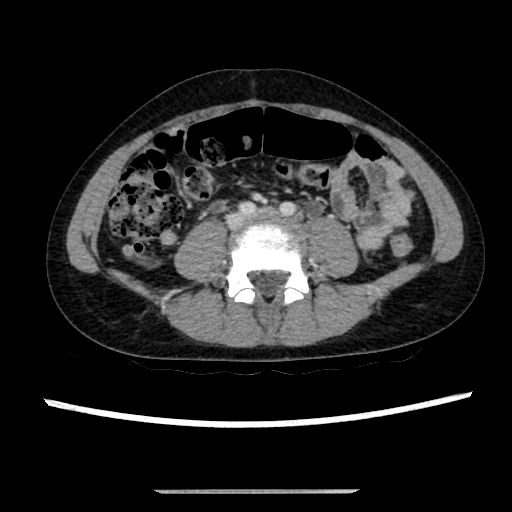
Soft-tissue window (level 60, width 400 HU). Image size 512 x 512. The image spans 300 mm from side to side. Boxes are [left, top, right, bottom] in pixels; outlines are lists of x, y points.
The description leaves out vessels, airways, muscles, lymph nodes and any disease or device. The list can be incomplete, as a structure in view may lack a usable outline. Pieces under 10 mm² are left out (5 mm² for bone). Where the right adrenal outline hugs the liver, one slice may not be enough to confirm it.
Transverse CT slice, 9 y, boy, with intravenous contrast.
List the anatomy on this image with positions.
- Small intestine: outline 177,125 182,125 185,128 182,149 176,155 172,155 167,152 165,154 171,164 173,178 169,187 166,189 160,189 153,183 152,177 154,170 150,159 143,148 159,131; [160, 229, 177, 245]; outline 359,133 370,135 389,152 389,157 406,171 400,184 406,190 416,191 408,227 392,231 379,250 367,254 361,253 356,245 356,228 333,212 329,199 333,170 353,149 with a hole 354,166 364,172 369,186 369,197 362,206 355,202 354,187 347,178 348,171; 27.0 cm²
- Large intestine: outline 138,152 143,152 149,160 152,169 151,183 159,190 175,194 186,210 182,223 146,241 144,251 162,263 152,269 138,265 123,253 122,246 131,241 110,234 105,212 116,181 128,161; outline 255,104 279,106 307,116 342,122 350,128 353,145 344,155 318,161 284,160 296,166 329,166 331,180 328,188 318,189 297,179 278,177 271,170 278,159 260,154 212,167 205,165 214,179 211,198 201,201 187,195 181,186 183,170 191,164 202,165 184,150 187,126 240,106; outline 403,232 409,235 414,244 414,248 407,256 399,258 392,253 389,246 389,239 391,236; 53.8 cm²
- Bones: outline 252,226 272,226 287,236 287,245 298,253 301,270 307,281 307,291 300,299 286,302 284,293 290,273 281,269 253,269 247,273 254,294 250,302 236,301 229,295 227,277 233,265 232,252 238,246 238,240
- Skin surface: outline 229,68 298,70 338,84 391,116 450,168 473,204 485,251 483,275 477,293 454,322 421,342 380,353 283,362 222,362 133,357 92,341 67,320 50,290 46,247 54,212 70,180 98,145 147,101 187,78